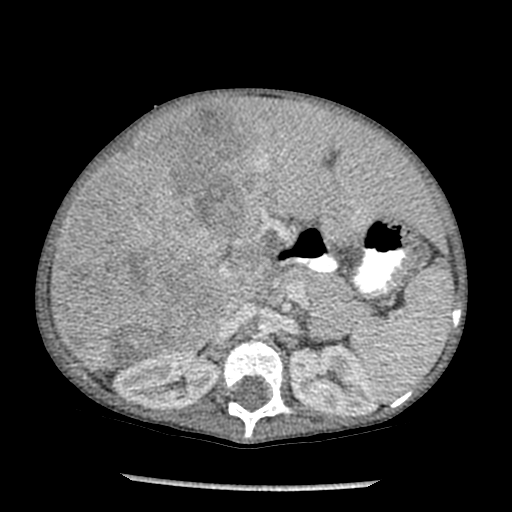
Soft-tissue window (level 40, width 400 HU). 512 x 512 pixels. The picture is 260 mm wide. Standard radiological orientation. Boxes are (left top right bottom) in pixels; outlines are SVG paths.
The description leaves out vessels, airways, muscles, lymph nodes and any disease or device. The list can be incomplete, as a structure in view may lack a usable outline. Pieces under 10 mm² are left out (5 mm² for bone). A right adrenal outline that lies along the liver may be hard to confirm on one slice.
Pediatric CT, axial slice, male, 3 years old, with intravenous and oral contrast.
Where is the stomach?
Outline M379 216H391L409 226L413 235L415 254L411 271L403 285L382 299L370 301L348 283L347 274L358 252L364 229L372 219Z.
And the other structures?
- Spinal canal: outline M249 376L262 379L268 384L270 388V396L268 400L262 406L253 411H249L241 405L233 394V390L236 384L243 378Z
- Liver: outline M213 96H257L300 101L341 112L374 129L394 144L421 176L446 228L449 252L441 250L408 219L391 213L372 216L361 228L354 244L333 243L316 225H301L276 253L266 279L201 349H174L127 363L104 376L97 375L69 352L54 324L50 278L62 224L90 179L134 133L165 110L190 100Z
- Spleen: outline M439 260L447 265L453 281V302L445 344L439 357L411 387L391 401L384 402L352 347V332L361 320L396 308L402 302L404 288L415 273Z
- Pancreas: outline M312 273L332 274L339 277L359 301L362 308L361 315L348 329H338L312 309L308 295V279Z
- Duodenum: outline M308 227L315 228L319 231L326 254L336 258L339 263L337 269L333 271L322 272L310 269L296 261H281V256L286 247Z
- Right kidney: outline M185 349H192L199 358L220 369L214 385L199 399L180 407L153 409L129 401L113 387L114 376L120 369L151 356Z
- Left kidney: outline M340 343L357 359L371 381L377 407L370 413L355 416L324 413L307 406L294 393L289 373L292 352L306 348L321 350Z
- Skeleton: outline M257 342L266 345L278 355L281 362L279 394L283 405L289 411L260 417L255 422L251 434L246 437L245 422L239 416L232 415L228 411L229 405L236 403L245 410L254 412L271 399L273 395L271 385L260 373H245L229 386L226 383L224 372L228 357L238 346Z; (391 392 410 407); (452 310 460 324)
- Outer skin contour: outline M221 88L289 90L352 108L403 141L428 168L444 193L455 217L465 256V321L455 352L442 374L421 397L396 416L346 431L266 443H235L147 423L111 411L73 385L50 357L36 319V273L44 240L64 196L95 155L143 114L174 98Z